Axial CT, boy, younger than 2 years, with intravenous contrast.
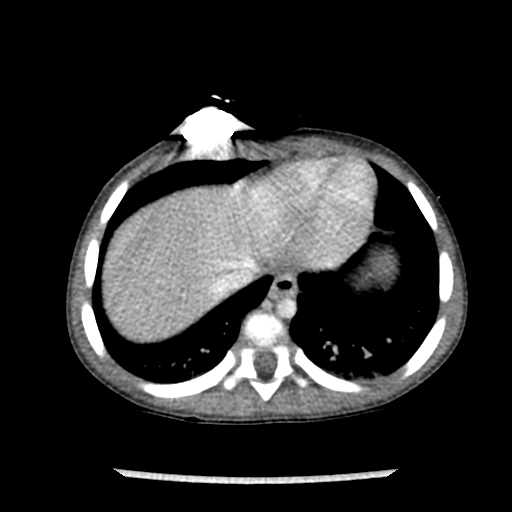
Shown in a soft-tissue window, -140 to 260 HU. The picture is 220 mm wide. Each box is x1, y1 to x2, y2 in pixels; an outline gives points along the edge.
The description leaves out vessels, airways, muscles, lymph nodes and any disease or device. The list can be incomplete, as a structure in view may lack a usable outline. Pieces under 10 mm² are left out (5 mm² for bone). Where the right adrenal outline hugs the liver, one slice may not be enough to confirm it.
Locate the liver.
Outline [244, 182, 247, 185, 239, 195, 241, 217, 249, 239, 268, 264, 256, 269, 243, 265, 216, 278, 209, 286, 211, 299, 203, 313, 169, 336, 141, 340, 122, 332, 108, 313, 103, 289, 106, 259, 119, 228, 142, 209, 174, 194, 206, 187, 232, 187]; area 30.2 cm².
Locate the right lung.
Outline [264, 278, 269, 279, 269, 285, 263, 298, 240, 317, 235, 339, 222, 358, 208, 369, 177, 379, 156, 380, 127, 369, 111, 354, 98, 325, 95, 310, 97, 299, 107, 322, 121, 339, 136, 346, 162, 344, 182, 335, 231, 297]; outline [202, 160, 216, 162, 243, 160, 256, 164, 256, 167, 232, 181, 196, 183, 168, 191, 133, 210, 108, 235, 108, 227, 116, 209, 132, 188, 151, 175, 173, 165]; area 17.4 cm².
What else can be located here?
Vertebral canal: x1=254 y1=353 x2=276 y2=373
Left lung: outline [376, 167, 406, 189, 433, 237, 437, 254, 435, 317, 416, 349, 388, 371, 373, 367, 342, 367, 338, 345, 329, 339, 321, 346, 329, 350, 327, 359, 324, 363, 317, 363, 290, 332, 291, 323, 299, 311, 300, 295, 307, 291, 321, 296, 331, 284, 337, 284, 351, 298, 365, 300, 394, 292, 404, 278, 404, 257, 396, 232, 377, 222, 380, 188]; area 24.5 cm²
Heart: outline [340, 154, 361, 158, 375, 176, 372, 222, 364, 240, 344, 260, 324, 269, 305, 268, 270, 256, 252, 236, 243, 206, 245, 194, 261, 177, 284, 164]; area 22.1 cm²
Esophagus: x1=270 y1=273 x2=296 y2=299
Bone: outline [85, 303, 87, 303, 92, 310, 95, 323, 101, 338, 103, 346, 103, 353, 101, 355, 98, 354, 92, 347, 83, 326, 81, 313, 82, 307]; x1=84 y1=239 x2=98 y2=286; x1=101 y1=182 x2=127 y2=223; outline [229, 351, 234, 356, 234, 364, 216, 384, 195, 394, 166, 398, 156, 396, 146, 391, 143, 387, 145, 384, 177, 384, 197, 378, 217, 366]; outline [250, 348, 253, 350, 252, 364, 256, 376, 254, 378, 241, 377, 236, 380, 235, 384, 231, 388, 226, 388, 224, 386, 224, 382, 231, 377, 241, 365, 241, 351, 243, 349]; x1=246 y1=314 x2=282 y2=345; outline [278, 346, 284, 346, 287, 349, 288, 362, 292, 371, 282, 378, 279, 385, 273, 393, 265, 400, 252, 385, 251, 382, 254, 381, 262, 384, 267, 384, 273, 382, 276, 379, 274, 375, 278, 364, 278, 355, 273, 349]; x1=293 y1=376 x2=305 y2=385; outline [298, 349, 300, 349, 303, 354, 314, 365, 327, 374, 355, 384, 360, 389, 358, 391, 339, 391, 330, 389, 318, 383, 300, 365, 296, 363, 295, 355]; outline [442, 318, 444, 319, 444, 328, 437, 345, 429, 357, 415, 371, 408, 375, 405, 375, 408, 362, 423, 343, 434, 325]; outline [409, 182, 411, 182, 418, 188, 433, 211, 436, 221, 435, 229, 431, 226, 412, 195, 408, 186]; x1=440 y1=252 x2=453 y2=301
Body surface (skin): outline [205, 108, 224, 110, 257, 133, 322, 128, 367, 138, 397, 155, 426, 184, 440, 204, 457, 242, 467, 292, 461, 335, 446, 360, 430, 376, 387, 405, 358, 415, 297, 423, 224, 425, 175, 419, 146, 411, 115, 393, 86, 368, 72, 345, 66, 315, 70, 263, 84, 220, 99, 193, 120, 169, 171, 134, 189, 116]